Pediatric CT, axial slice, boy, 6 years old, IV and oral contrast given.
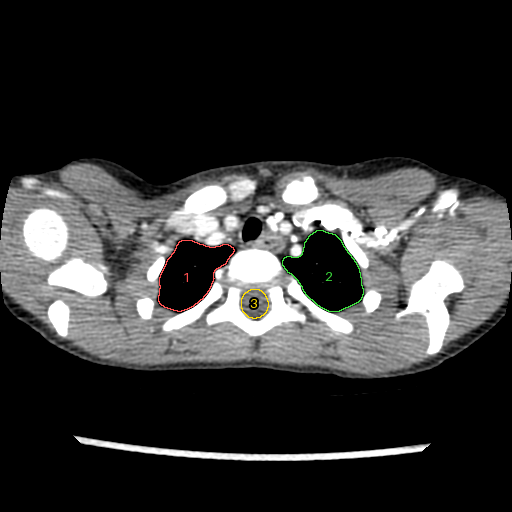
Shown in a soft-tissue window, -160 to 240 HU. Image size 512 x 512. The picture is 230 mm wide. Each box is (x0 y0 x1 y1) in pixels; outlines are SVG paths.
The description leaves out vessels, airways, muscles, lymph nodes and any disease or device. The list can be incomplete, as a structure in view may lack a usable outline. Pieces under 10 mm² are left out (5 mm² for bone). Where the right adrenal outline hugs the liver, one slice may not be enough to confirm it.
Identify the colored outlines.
1: right lung
2: left lung
3: spinal canal
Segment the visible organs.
The spinal canal is at (241 289 268 318). Right lung: outline M181 240H192L210 247L228 244L233 247L234 251L226 263L214 271L211 286L203 298L193 306L177 311L159 303V277L167 259Z; about 7.0 cm² on this slice. The left lung is at outline M316 230L335 234L359 268L362 297L358 302L339 311H328L317 305L282 265L284 257H297L302 253L304 242Z; about 8.6 cm² on this slice. Esophagus at (260 232 280 248). The skeleton is at (23 209 67 260); (48 258 106 296); (48 300 69 336); (137 297 153 319); (147 257 164 281); outline M215 283H218L221 287L222 291L220 296L209 304L196 319L177 329L165 330L163 328L164 324L170 318L193 308L202 301L212 289Z; (187 187 224 211); outline M275 286L281 288L284 302L304 316L303 321L294 320L282 322L259 335H250L230 321L211 324L207 322L206 319L208 315L225 303L228 291L231 287L237 288L240 291L238 301L240 311L252 321L263 319L271 310L272 303L268 290Z; (228 249 280 283); (284 180 315 202); outline M292 280H294L297 283L303 294L317 307L348 321L351 324L352 329L347 333L336 332L323 320L317 317L305 304L289 293L288 285Z; (344 237 366 265); (363 290 380 312); outline M437 260L448 263L458 272L462 279L463 287L459 291L449 293L443 299L449 316V323L440 348L433 353H428L430 339L426 317L421 312L416 311L399 317H397V314L408 306L412 286L429 271L432 263Z. Outer skin contour: outline M382 157L409 158L478 182L496 192L510 208V303L485 334L428 370L392 378L349 379L259 368L121 369L86 361L60 349L20 320L1 300L0 229L4 211L1 207L12 185L22 176L89 158L107 160L149 180L165 182L211 168L250 162L303 160L350 163Z.